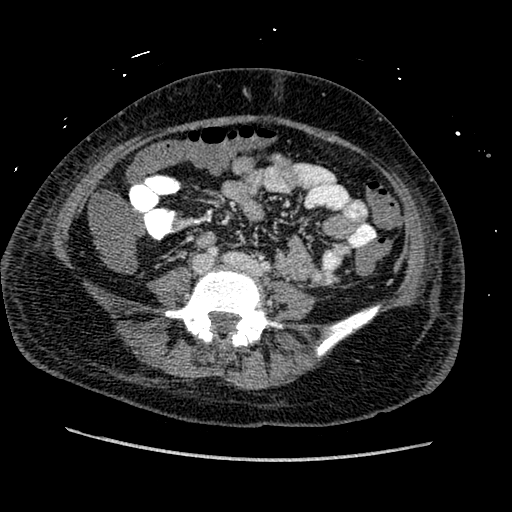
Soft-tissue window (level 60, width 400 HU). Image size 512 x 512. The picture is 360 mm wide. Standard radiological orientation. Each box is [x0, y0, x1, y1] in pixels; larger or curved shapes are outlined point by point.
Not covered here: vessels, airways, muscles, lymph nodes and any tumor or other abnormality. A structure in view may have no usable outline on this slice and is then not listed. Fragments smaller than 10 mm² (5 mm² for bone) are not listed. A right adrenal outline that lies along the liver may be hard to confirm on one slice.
CT, axial slice, 12 y, girl, with intravenous and oral contrast.
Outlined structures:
- Large intestine: outline 101,188 117,192 140,214 143,238 139,262 137,268 130,273 122,273 109,268 100,260 96,252 88,219 88,205 92,195; outline 247,125 272,128 277,132 277,138 267,148 236,159 227,172 217,174 194,163 185,162 148,173 137,183 127,182 128,168 134,156 160,138 211,126; outline 376,180 386,183 397,197 401,209 402,227 399,237 389,254 371,276 362,277 358,273 357,257 359,251 376,234 367,204 368,185
- Small intestine: outline 159,174 169,174 179,181 177,190 166,193 161,198 159,203 162,206 190,219 199,218 207,208 211,208 211,223 184,227 160,240 152,237 146,230 141,211 128,198 127,190 129,186 139,184; [195, 231, 216, 248]; outline 268,152 283,154 296,163 311,163 329,170 335,180 365,206 373,235 336,269 329,285 312,288 295,281 280,273 272,258 275,246 284,247 292,237 298,236 312,262 318,265 332,242 321,232 320,225 333,214 332,210 306,208 304,193 299,189 290,194 264,190 257,201 267,210 267,217 263,222 254,224 246,218 240,205 224,192 224,184 236,179 232,168 237,161
- Bones: outline 219,271 235,272 249,277 259,294 259,305 254,309 262,311 269,323 277,325 267,323 257,339 246,345 235,345 232,336 238,331 236,326 241,319 239,314 210,311 208,317 212,337 209,341 190,331 181,317 166,315 167,311 184,308 200,280 210,272; outline 375,307 377,308 377,310 368,320 361,325 353,328 350,332 338,339 323,353 319,355 318,354 317,349 319,346 333,333 331,329 333,326 347,320 356,314 368,311
- Skin surface: outline 226,68 289,70 318,76 351,90 374,106 396,128 437,183 459,234 465,285 461,335 455,360 445,378 426,395 374,418 334,427 268,426 241,430 203,426 168,419 63,381 38,369 20,351 1,296 0,258 42,183 80,141 129,104 186,76